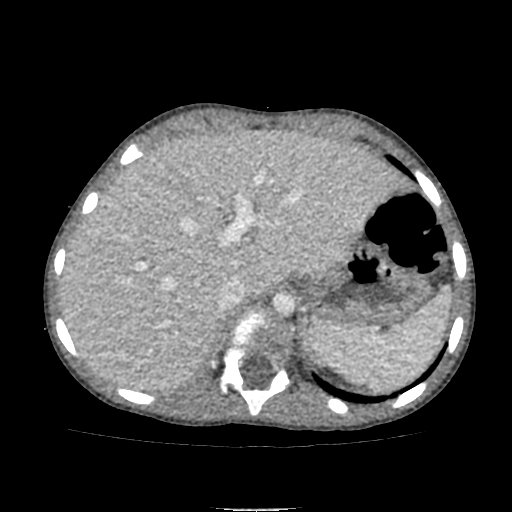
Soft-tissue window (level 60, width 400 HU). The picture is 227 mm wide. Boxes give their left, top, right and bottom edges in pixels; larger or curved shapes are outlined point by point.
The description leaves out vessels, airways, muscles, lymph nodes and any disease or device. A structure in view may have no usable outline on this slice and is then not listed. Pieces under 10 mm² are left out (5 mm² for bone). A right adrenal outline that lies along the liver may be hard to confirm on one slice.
Axial CT, 4-year-old male, IV contrast given.
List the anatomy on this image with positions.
The vertebral canal is at left=240, top=355, right=274, bottom=384. The left lung is at outline (318, 379) (321, 379) (330, 386) (338, 388) (344, 392) (358, 394) (360, 396) (377, 396) (384, 398) (369, 403) (357, 403) (355, 401) (349, 401) (347, 399) (343, 399) (328, 392) (323, 387) (320, 386); left=388, top=157, right=406, bottom=172; left=420, top=366, right=433, bottom=379. Liver at outline (250, 130) (288, 131) (359, 148) (389, 166) (409, 185) (382, 198) (365, 215) (349, 247) (329, 272) (293, 272) (267, 291) (246, 295) (222, 313) (203, 361) (180, 383) (166, 388) (144, 389) (123, 385) (99, 374) (76, 347) (61, 306) (64, 267) (76, 232) (114, 183) (158, 146) (191, 136). Spleen at outline (446, 284) (451, 287) (451, 299) (443, 335) (424, 368) (398, 387) (376, 391) (352, 384) (329, 368) (311, 344) (308, 328) (314, 320) (357, 322) (383, 333) (422, 307). Stomach: outline (362, 246) (375, 250) (393, 266) (424, 279) (432, 288) (431, 295) (414, 311) (391, 322) (338, 318) (317, 311) (306, 295) (305, 286) (330, 276) (349, 252). Large bowel at outline (405, 188) (415, 189) (429, 200) (445, 230) (449, 245) (449, 264) (436, 275) (422, 276) (397, 266) (377, 246) (365, 240) (362, 234) (362, 225) (373, 209). The left adrenal is at outline (304, 329) (306, 330) (307, 340) (310, 347) (323, 365) (314, 363) (306, 353) (302, 338) (302, 332). Bone at left=55, top=250, right=65, bottom=274; left=57, top=319, right=76, bottom=355; left=82, top=193, right=98, bottom=213; left=118, top=389, right=153, bottom=404; left=121, top=145, right=142, bottom=164; outline (233, 348) (243, 351) (243, 354) (238, 360) (238, 369) (242, 379) (241, 388) (243, 390) (263, 391) (269, 389) (272, 380) (281, 370) (285, 372) (289, 380) (285, 387) (281, 391) (269, 397) (255, 414) (250, 412) (248, 403) (241, 393) (231, 383) (226, 383) (226, 390) (222, 390) (221, 378) (226, 367) (224, 359) (228, 351); left=234, top=313, right=263, bottom=344; left=328, top=399, right=347, bottom=414; left=393, top=383, right=425, bottom=407; left=416, top=171, right=439, bottom=205; left=449, top=317, right=462, bottom=351; left=452, top=243, right=465, bottom=278. Body surface (skin) at outline (196, 103) (270, 111) (349, 110) (387, 127) (428, 167) (453, 209) (471, 255) (475, 311) (471, 335) (461, 361) (448, 381) (426, 403) (399, 419) (355, 431) (294, 431) (255, 425) (187, 426) (114, 407) (88, 391) (66, 368) (50, 339) (43, 303) (46, 263) (56, 234) (84, 186) (127, 136) (166, 111).